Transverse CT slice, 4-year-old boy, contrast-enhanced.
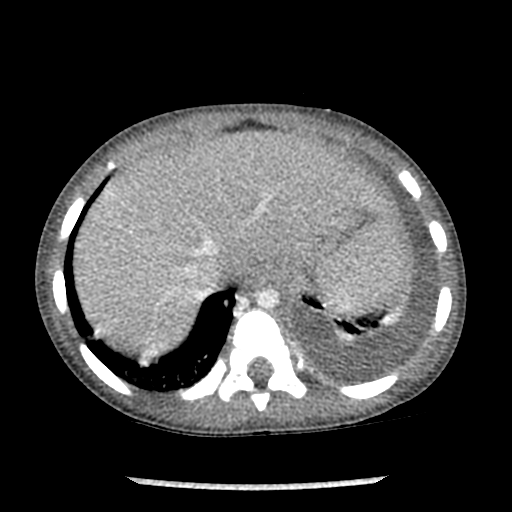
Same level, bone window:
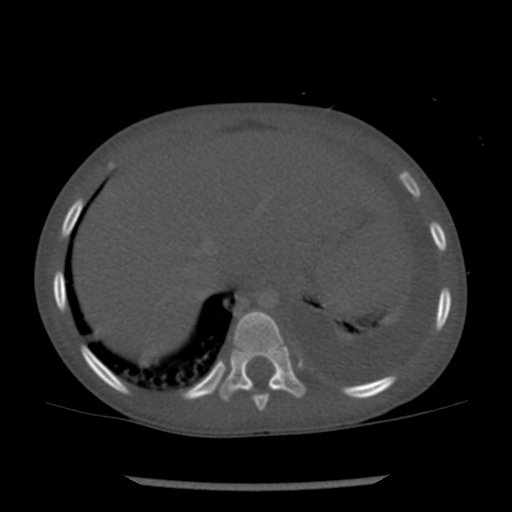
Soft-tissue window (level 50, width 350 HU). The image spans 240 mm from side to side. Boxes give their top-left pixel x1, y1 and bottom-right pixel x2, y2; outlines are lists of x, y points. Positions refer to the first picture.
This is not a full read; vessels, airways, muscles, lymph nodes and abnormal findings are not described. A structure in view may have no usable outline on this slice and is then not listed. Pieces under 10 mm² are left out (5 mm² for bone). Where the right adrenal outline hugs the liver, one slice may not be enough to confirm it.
Structures:
Right lung: outline [69, 253, 71, 258, 69, 261, 71, 266, 71, 279, 73, 290, 75, 292, 79, 310, 83, 315, 83, 319, 90, 330, 88, 333, 85, 334, 82, 334, 76, 326, 72, 314, 72, 309, 70, 307, 70, 303, 68, 300, 68, 293, 66, 290, 66, 277, 64, 271, 66, 268, 67, 256]; outline [93, 342, 100, 342, 113, 354, 134, 364, 139, 369, 139, 374, 132, 375, 129, 373, 128, 369, 124, 369, 120, 372, 113, 371, 89, 347, 90, 343]; outline [221, 293, 229, 294, 223, 298, 221, 303, 231, 313, 231, 319, 223, 342, 209, 368, 202, 375, 196, 368, 196, 365, 208, 357, 208, 354, 205, 353, 195, 360, 191, 375, 187, 376, 180, 369, 170, 379, 163, 373, 158, 382, 155, 382, 151, 377, 144, 385, 140, 384, 139, 382, 145, 378, 143, 370, 158, 366, 165, 358, 176, 353, 186, 344, 195, 330, 204, 303, 211, 296]
Liver: outline [240, 131, 290, 134, 347, 154, 369, 170, 391, 193, 399, 217, 374, 216, 362, 204, 336, 207, 280, 257, 262, 265, 243, 267, 205, 291, 196, 303, 186, 332, 165, 351, 142, 357, 111, 344, 87, 322, 76, 280, 75, 249, 95, 200, 111, 180, 142, 158, 182, 144]
Esophagus: x1=241 y1=269 x2=267 y2=290
Spinal canal: x1=248 y1=356 x2=273 y2=387
Stomach: outline [349, 207, 365, 210, 369, 213, 369, 216, 346, 234, 336, 245, 324, 249, 319, 254, 303, 287, 295, 288, 280, 283, 274, 276, 273, 265, 288, 255, 320, 222, 330, 215]
Spleen: outline [376, 220, 396, 220, 405, 231, 407, 251, 400, 289, 389, 303, 371, 311, 349, 315, 332, 313, 324, 304, 318, 288, 318, 264, 327, 252, 339, 248, 359, 228]
Skeleton: x1=53 y1=270 x2=66 y2=312; x1=61 y1=198 x2=83 y2=238; outline [82, 345, 84, 345, 125, 385, 129, 393, 122, 393, 114, 389, 102, 380, 92, 370, 82, 355, 80, 350, 80, 347]; x1=108 y1=162 x2=113 y2=168; outline [220, 359, 224, 363, 226, 368, 221, 377, 220, 382, 213, 392, 192, 400, 185, 399, 182, 396, 182, 393, 201, 381, 211, 371]; outline [252, 310, 266, 313, 279, 328, 289, 351, 293, 372, 305, 387, 302, 396, 296, 397, 284, 390, 271, 389, 268, 381, 274, 368, 265, 357, 256, 356, 246, 366, 246, 374, 252, 381, 253, 388, 238, 389, 227, 401, 220, 397, 219, 388, 231, 369, 230, 354, 235, 347, 233, 337, 239, 315]; x1=251 y1=393 x2=269 y2=410; x1=298 y1=358 x2=302 y2=368; outline [389, 375, 394, 375, 396, 377, 394, 382, 388, 388, 368, 398, 353, 398, 346, 395, 341, 390, 345, 386, 353, 386, 371, 382]; x1=399 y1=171 x2=420 y2=198; x1=429 y1=221 x2=446 y2=251; x1=435 y1=287 x2=451 y2=330
Outer skin contour: outline [247, 102, 321, 107, 368, 124, 398, 145, 418, 165, 439, 194, 453, 222, 466, 282, 465, 315, 457, 345, 443, 370, 422, 392, 402, 405, 357, 425, 327, 431, 243, 437, 204, 437, 149, 427, 126, 417, 90, 391, 62, 359, 43, 323, 35, 289, 40, 237, 58, 195, 84, 161, 118, 132, 157, 114, 199, 105]